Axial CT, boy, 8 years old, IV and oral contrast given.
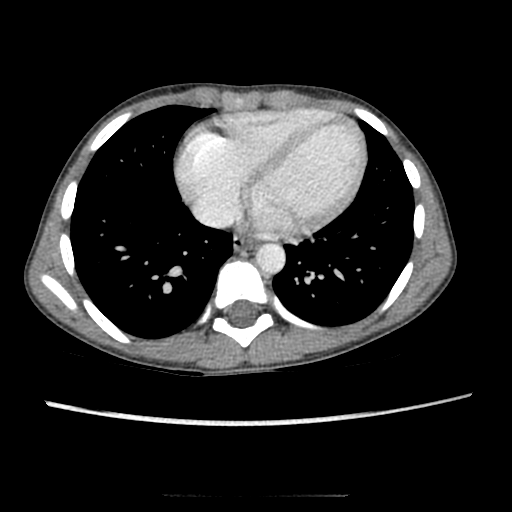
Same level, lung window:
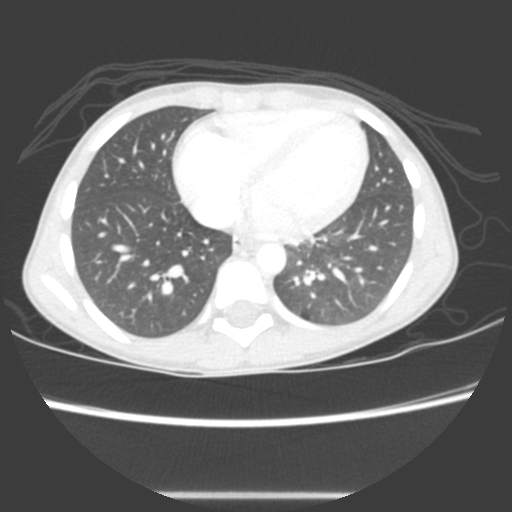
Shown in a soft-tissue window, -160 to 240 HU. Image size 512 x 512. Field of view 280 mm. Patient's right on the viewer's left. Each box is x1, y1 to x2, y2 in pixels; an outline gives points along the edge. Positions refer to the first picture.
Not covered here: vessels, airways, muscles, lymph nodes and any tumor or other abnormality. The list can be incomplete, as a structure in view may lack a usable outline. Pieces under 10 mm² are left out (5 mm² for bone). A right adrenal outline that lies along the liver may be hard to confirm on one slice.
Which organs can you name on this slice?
Right lung, heart, spinal canal, esophagus and left lung.
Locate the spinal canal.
At x1=228 y1=300 x2=257 y2=326.
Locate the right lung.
Outline [165, 106, 188, 106, 207, 111, 191, 122, 177, 140, 171, 157, 171, 171, 179, 200, 193, 218, 203, 226, 231, 236, 231, 254, 218, 267, 207, 301, 189, 324, 162, 337, 142, 337, 129, 333, 107, 317, 83, 285, 72, 248, 72, 213, 78, 186, 98, 150, 131, 120] with a hole [118, 243, 125, 245, 131, 256, 123, 262, 119, 260, 122, 254, 113, 248] with a hole [176, 264, 183, 268, 188, 281, 180, 276, 171, 278, 174, 288, 170, 294, 163, 294, 161, 275].
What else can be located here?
Heart: outline [296, 107, 335, 112, 352, 119, 357, 125, 364, 142, 365, 162, 361, 179, 348, 205, 313, 232, 292, 240, 242, 237, 199, 221, 185, 205, 175, 174, 174, 157, 184, 133, 196, 121, 210, 115]
Esophagus: x1=234 y1=239 x2=256 y2=258
Left lung: outline [362, 122, 384, 137, 399, 159, 411, 187, 411, 250, 393, 284, 372, 311, 349, 323, 313, 323, 291, 311, 280, 300, 273, 281, 286, 265, 286, 246, 296, 247, 305, 242, 313, 244, 319, 240, 315, 234, 342, 214, 355, 199, 368, 165, 368, 143] with a hole [334, 267, 344, 274, 344, 282, 334, 276, 331, 271] with a hole [307, 269, 325, 277, 313, 280, 307, 286, 301, 279]
Skeleton: outline [45, 275, 54, 279, 67, 292, 75, 303, 74, 308, 72, 309, 68, 307, 42, 281, 42, 277]; x1=59 y1=235 x2=73 y2=273; x1=61 y1=182 x2=76 y2=218; outline [85, 301, 90, 302, 111, 322, 127, 339, 127, 341, 121, 342, 103, 330, 88, 313, 84, 305]; outline [124, 114, 128, 114, 126, 120, 103, 143, 95, 149, 93, 149, 91, 145, 95, 137, 112, 120]; outline [263, 314, 270, 315, 272, 320, 271, 325, 262, 330, 246, 346, 242, 346, 232, 337, 221, 331, 214, 329, 213, 327, 213, 324, 217, 318, 223, 319, 233, 328, 243, 329, 251, 327]; x1=215 y1=261 x2=266 y2=307; outline [275, 297, 286, 311, 308, 325, 300, 325, 282, 316, 274, 303]; x1=355 y1=109 x2=386 y2=133; outline [409, 263, 412, 265, 412, 270, 408, 280, 397, 297, 386, 308, 383, 308, 390, 296, 390, 292, 394, 284]; x1=404 y1=160 x2=420 y2=187; x1=414 y1=205 x2=424 y2=237
Outer skin contour: outline [200, 82, 300, 84, 331, 88, 356, 96, 383, 114, 423, 158, 445, 204, 456, 261, 453, 274, 439, 296, 408, 323, 341, 355, 274, 371, 233, 375, 198, 375, 144, 367, 80, 341, 47, 318, 27, 292, 24, 270, 44, 207, 68, 158, 87, 132, 122, 102, 154, 88]